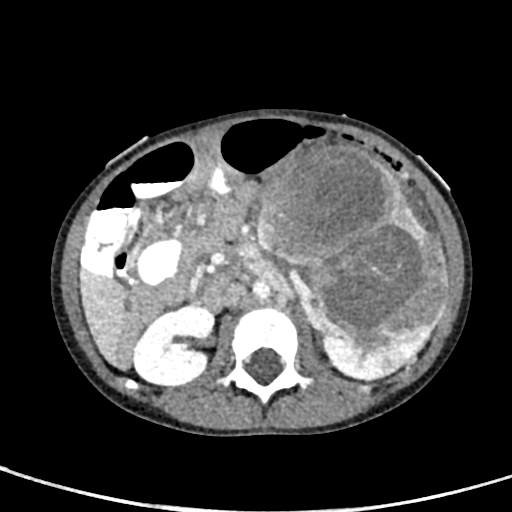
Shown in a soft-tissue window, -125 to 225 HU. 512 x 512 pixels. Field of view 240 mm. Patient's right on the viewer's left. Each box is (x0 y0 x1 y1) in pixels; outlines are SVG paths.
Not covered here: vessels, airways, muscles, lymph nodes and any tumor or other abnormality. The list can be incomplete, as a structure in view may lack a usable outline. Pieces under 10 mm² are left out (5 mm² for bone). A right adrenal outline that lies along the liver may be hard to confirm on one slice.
Axial CT, female, 3 years old, contrast given.
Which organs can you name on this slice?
Liver, small intestine, large intestine, right kidney, duodenum, spinal canal and left kidney.
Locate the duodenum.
At (196 278 211 299).
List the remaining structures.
Liver: outline M82 267L119 283L127 292V302L117 348V364L115 366L103 356L98 348L84 313L80 287V270Z
Small intestine: outline M221 124L227 126L217 140L219 157L235 172L261 184L260 194L249 208L239 231L237 251L231 254L213 251L207 263L200 262L195 267L187 289L193 300L170 308L147 322L135 339L130 367L122 371L118 367L119 349L128 292L138 284V280L128 269L131 255L126 247H119L112 254L115 279L81 264L80 251L86 228L99 243L111 244L122 236L130 214L146 201L148 216L160 231L178 237L205 232L218 199L215 191H195L179 203L170 201L168 197L190 179L198 160L195 147L184 137Z; outline M217 272L228 274L232 278V281L223 292L220 310L217 313H215L211 308L206 307L204 305V299L206 291L213 283L212 275Z
Large intestine: outline M177 140L189 143L196 155L193 169L185 182L165 195L143 199L138 203L127 215L125 226L115 240L108 243L98 240L90 230V219L108 183L120 170L140 156Z; (113 249 136 286); outline M252 118H280L354 134L395 157L406 167L409 178L401 181L376 155L346 142L306 147L262 175L241 173L225 162L220 154L219 144L223 133L231 125Z
Right kidney: outline M187 306L210 311L214 319L213 332L202 340L176 333L170 338L168 347L173 350H197L204 353L208 359L204 370L194 379L181 385H159L143 379L133 364V353L140 334L161 315Z
Spinal canal: (244 348 285 384)
Left kidney: outline M335 144L359 148L391 172L417 222L439 236L445 257L449 294L439 321L425 344L407 363L375 380L346 375L330 363L324 348L309 268L281 259L262 246L257 236L262 191L271 176L297 154Z
Bones: outline M267 308L282 313L293 325L297 341L293 368L298 375L308 379L309 382L304 387L296 382L289 387L277 389L264 402L256 393L239 387L233 379H230L227 384H224L222 380L236 367V355L232 342L240 320L254 310Z with a hole M261 346L273 348L286 362L285 369L264 387L241 367V361Z
Skin surface: outline M263 109L325 112L366 122L404 144L443 179L461 213L471 250L473 279L465 323L441 368L412 397L357 425L311 435L253 434L239 437H212L171 429L129 413L113 403L86 378L72 358L58 328L50 293V268L56 238L74 201L125 150L191 122Z